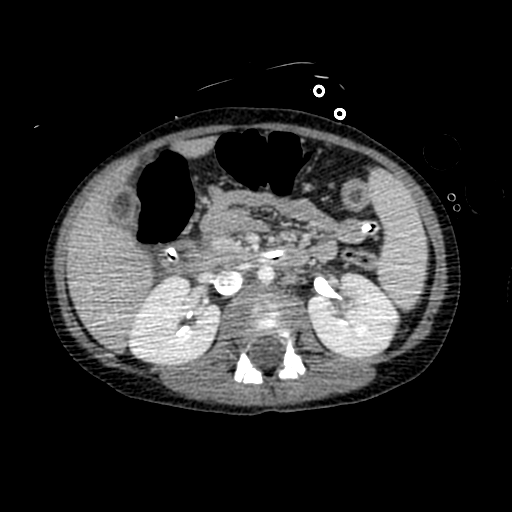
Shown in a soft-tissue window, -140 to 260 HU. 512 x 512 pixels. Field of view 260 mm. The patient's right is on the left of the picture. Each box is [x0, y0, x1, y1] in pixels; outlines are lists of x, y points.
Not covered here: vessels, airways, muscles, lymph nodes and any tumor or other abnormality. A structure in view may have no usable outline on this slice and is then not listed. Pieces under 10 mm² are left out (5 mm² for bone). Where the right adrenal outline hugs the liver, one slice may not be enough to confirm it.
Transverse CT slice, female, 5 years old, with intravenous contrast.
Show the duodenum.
At [162, 246, 178, 263].
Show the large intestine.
Outline 244,126 284,127 302,132 317,143 317,160 294,195 286,198 234,184 215,183 203,192 185,234 153,247 138,245 134,240 136,194 131,176 140,160 148,153 165,147 190,160 200,159 210,151 221,132; [340, 178, 368, 212]; [340, 247, 377, 269].
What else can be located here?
Liver: outline 130,160 134,161 133,164 125,180 109,197 105,216 125,232 133,246 147,255 151,282 129,320 125,348 117,352 100,341 79,317 68,289 65,254 70,230 84,203 110,174; [174, 136, 212, 155]
Gallbladder: [108, 188, 132, 223]
Spleen: outline 376,167 392,173 407,188 415,202 427,242 428,259 423,289 418,303 409,311 403,310 391,300 378,276 385,237 371,197 370,172
Pancreas: [208, 236, 239, 254]
Small intestine: outline 213,186 285,200 307,199 335,219 373,219 380,228 360,242 340,241 334,258 329,261 313,261 292,267 274,266 255,258 282,248 308,246 325,236 308,224 290,219 271,207 236,204 235,210 246,212 269,227 205,237 201,224 210,206 209,189
Right kidney: outline 171,275 180,276 189,282 188,300 192,304 219,307 220,316 214,340 204,354 191,361 151,363 140,360 129,347 132,325 150,292
Left kidney: outline 345,272 359,274 373,283 391,303 398,316 397,327 389,345 370,356 346,356 326,347 316,333 308,312 308,300 313,296 344,299 339,290 339,278
Skeleton: [234, 354, 262, 383]; [261, 319, 274, 326]; outline 288,344 291,345 294,353 299,357 305,369 303,373 299,373 295,378 281,378 279,376 280,371 284,368 283,361
Outer skin contour: outline 226,106 285,108 342,120 408,162 437,193 449,214 457,243 459,297 441,348 416,377 390,391 356,403 305,411 227,415 171,407 125,395 89,373 64,348 48,310 44,258 56,217 72,191 95,166 137,136 185,114